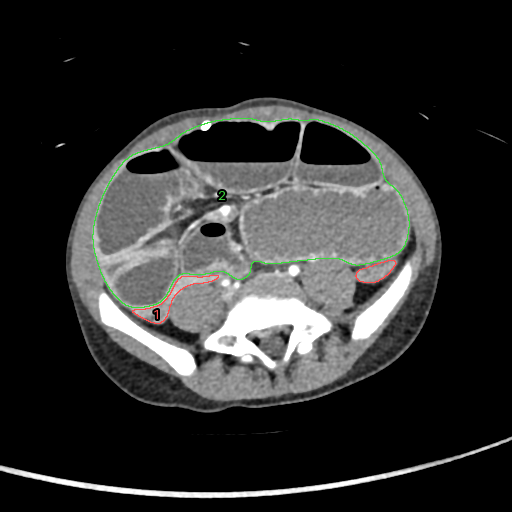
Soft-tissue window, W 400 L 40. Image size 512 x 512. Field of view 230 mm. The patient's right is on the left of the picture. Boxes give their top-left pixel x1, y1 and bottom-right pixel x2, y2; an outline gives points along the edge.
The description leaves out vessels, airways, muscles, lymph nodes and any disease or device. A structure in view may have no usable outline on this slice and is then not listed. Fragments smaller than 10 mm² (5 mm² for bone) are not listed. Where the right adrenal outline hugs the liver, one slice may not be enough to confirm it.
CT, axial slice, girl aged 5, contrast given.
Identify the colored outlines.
1: large bowel
2: small bowel
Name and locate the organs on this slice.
Small bowel: outline [230, 118, 261, 121, 318, 119, 338, 126, 360, 140, 379, 159, 385, 179, 399, 192, 407, 209, 409, 227, 403, 248, 390, 257, 359, 265, 338, 258, 281, 263, 254, 261, 249, 274, 242, 279, 223, 271, 183, 273, 156, 304, 131, 307, 122, 303, 104, 281, 92, 239, 98, 205, 109, 181, 132, 154, 167, 144, 195, 126]. Large bowel at outline [209, 275, 218, 275, 218, 277, 212, 281, 194, 283, 181, 289, 172, 299, 167, 316, 160, 323, 150, 322, 132, 312, 132, 310, 134, 309, 144, 309, 160, 304, 170, 293, 177, 279, 181, 276, 201, 277]; x1=355 y1=260 x2=396 y2=282. Bone at outline [103, 293, 124, 315, 143, 330, 168, 344, 187, 351, 193, 358, 195, 365, 193, 371, 188, 375, 178, 373, 167, 361, 148, 346, 125, 332, 104, 323, 101, 319, 99, 308, 99, 297]; outline [249, 296, 299, 301, 321, 314, 330, 327, 312, 341, 309, 351, 300, 353, 296, 345, 286, 360, 284, 357, 294, 328, 292, 324, 271, 325, 248, 332, 245, 337, 275, 363, 273, 367, 267, 366, 257, 355, 251, 353, 251, 359, 245, 361, 241, 356, 206, 348, 204, 343, 208, 337, 219, 330, 231, 310]; outline [407, 264, 411, 268, 411, 274, 407, 287, 401, 297, 383, 321, 367, 337, 357, 339, 353, 338, 352, 333, 357, 318, 387, 291]. Body surface (skin) at outline [257, 98, 289, 100, 352, 124, 380, 139, 408, 164, 429, 195, 441, 236, 439, 275, 429, 312, 412, 343, 393, 362, 358, 382, 314, 399, 276, 407, 214, 412, 141, 401, 104, 373, 82, 334, 66, 274, 66, 245, 76, 210, 104, 167, 154, 122, 178, 112, 224, 108].